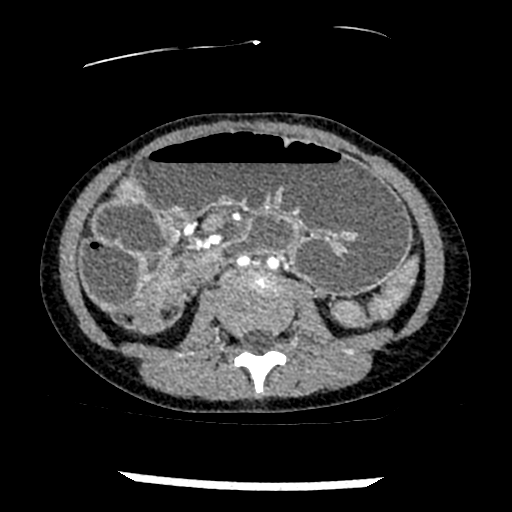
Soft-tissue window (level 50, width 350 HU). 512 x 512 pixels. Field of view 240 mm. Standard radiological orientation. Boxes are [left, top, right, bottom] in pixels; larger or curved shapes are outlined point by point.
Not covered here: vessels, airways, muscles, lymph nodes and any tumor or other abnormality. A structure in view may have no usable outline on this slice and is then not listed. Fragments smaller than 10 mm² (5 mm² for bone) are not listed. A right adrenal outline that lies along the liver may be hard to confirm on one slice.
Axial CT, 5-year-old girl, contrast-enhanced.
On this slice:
[{"structure": "small bowel", "location": ["outline 234,129 279,134 323,144 370,168 396,194 410,220 410,243 399,266 372,289 339,295 324,292 304,280 283,254 254,253 222,263 221,245 246,225 250,214 236,205 218,204 179,227 168,259 130,301 110,310 99,307 84,288 78,268 79,247 91,234 90,222 95,210 111,195 130,165 144,154 203,134"]},
{"structure": "large bowel", "location": ["outline 215,248 219,249 217,271 189,289 180,314 169,326 157,333 144,334 131,327 120,325 112,319 110,313 130,303 173,257 188,252 206,252", "outline 416,253 419,255 417,277 408,296 397,306 391,317 375,320 360,327 347,327 332,314 331,308 333,304 341,300 352,300 365,307 372,297 380,293 384,282 394,275"]},
{"structure": "bone", "location": ["outline 269,351 277,351 282,353 286,357 286,360 283,364 274,365 268,371 262,383 263,390 257,392 255,389 254,380 249,369 245,366 234,365 234,359 244,352 248,352 257,356 262,356", "[256, 278, 266, 287]"]},
{"structure": "body surface (skin)", "location": ["outline 266,112 310,114 343,124 401,158 434,189 453,216 469,259 470,289 461,321 442,350 414,375 389,389 348,403 279,414 199,414 165,409 143,401 88,367 67,346 48,315 41,292 40,263 52,218 70,189 90,168 118,148 159,126 196,115"]}]